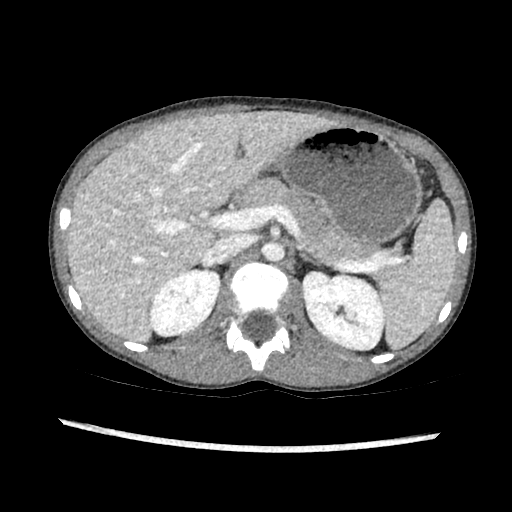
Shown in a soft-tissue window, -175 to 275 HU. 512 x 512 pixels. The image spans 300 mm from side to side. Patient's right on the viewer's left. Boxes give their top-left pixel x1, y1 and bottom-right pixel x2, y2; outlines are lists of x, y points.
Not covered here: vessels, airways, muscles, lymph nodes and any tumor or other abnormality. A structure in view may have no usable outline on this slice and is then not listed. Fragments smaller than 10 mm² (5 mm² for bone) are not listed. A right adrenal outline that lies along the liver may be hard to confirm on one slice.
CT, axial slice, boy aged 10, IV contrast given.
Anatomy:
Spinal canal: outline [253, 313, 264, 313, 273, 317, 276, 321, 275, 330, 265, 337, 253, 337, 247, 334, 242, 328, 242, 321, 247, 316]. Liver: outline [238, 112, 293, 112, 336, 123, 306, 133, 275, 152, 257, 175, 243, 187, 233, 190, 222, 206, 190, 213, 186, 220, 212, 231, 214, 241, 195, 264, 166, 279, 155, 292, 148, 310, 149, 340, 133, 341, 115, 334, 88, 308, 70, 269, 70, 217, 80, 186, 105, 157, 144, 134, 181, 120]; 96.7 cm². Spleen: outline [435, 199, 446, 204, 451, 218, 454, 240, 451, 279, 426, 328, 403, 347, 392, 349, 386, 340, 385, 314, 378, 281, 410, 261, 418, 225]; 22.6 cm². The stomach is at outline [331, 127, 352, 127, 381, 134, 414, 169, 421, 185, 419, 207, 410, 223, 391, 239, 368, 245, 347, 237, 310, 196, 288, 184, 277, 169, 267, 166, 273, 156, 298, 140]; 40.3 cm². The pancreas is at outline [263, 179, 275, 179, 283, 184, 291, 195, 289, 201, 265, 203, 255, 206, 246, 205, 242, 201, 242, 196, 244, 192, 249, 186]; outline [329, 228, 335, 229, 342, 236, 357, 244, 376, 247, 377, 249, 371, 254, 356, 260, 322, 259, 314, 255, 308, 249, 305, 237, 309, 234, 318, 234]; x1=369 y1=263 x2=403 y2=279; 9.5 cm². Small intestine: outline [294, 191, 307, 196, 331, 222, 331, 225, 315, 233, 303, 233, 290, 208, 292, 193]; 3.7 cm². Left adrenal gland at x1=300 y1=252 x2=320 y2=266. Right kidney: outline [191, 270, 212, 271, 219, 276, 219, 286, 211, 311, 199, 324, 187, 331, 170, 336, 160, 335, 150, 322, 150, 310, 154, 298, 168, 280]; 11.7 cm². Left kidney at outline [313, 271, 329, 276, 354, 276, 373, 288, 382, 308, 383, 323, 379, 339, 372, 348, 356, 350, 345, 347, 323, 335, 314, 326, 308, 316, 303, 293, 303, 279]; 16.8 cm². The bones are at x1=59 y1=208 x2=70 y2=229; x1=68 y1=286 x2=82 y2=309; x1=124 y1=341 x2=146 y2=352; outline [233, 319, 237, 322, 236, 325, 240, 330, 242, 337, 252, 342, 256, 348, 259, 348, 265, 342, 269, 341, 281, 327, 283, 327, 287, 332, 289, 346, 284, 348, 283, 353, 277, 350, 272, 351, 267, 357, 261, 370, 253, 369, 251, 361, 244, 351, 238, 350, 235, 352, 227, 345, 226, 335]; outline [252, 262, 271, 265, 282, 272, 287, 278, 286, 290, 277, 301, 278, 305, 274, 311, 259, 307, 245, 313, 236, 311, 239, 308, 238, 301, 230, 287, 238, 270]; x1=371 y1=353 x2=393 y2=363; x1=438 y1=302 x2=451 y2=321; x1=457 y1=232 x2=467 y2=253. Skin surface: outline [211, 96, 301, 98, 356, 108, 421, 132, 446, 154, 462, 177, 471, 199, 475, 222, 475, 261, 461, 310, 431, 349, 376, 383, 346, 391, 308, 393, 262, 382, 227, 389, 192, 389, 163, 381, 114, 357, 82, 331, 58, 294, 48, 249, 50, 211, 64, 174, 85, 146, 113, 126, 171, 104].